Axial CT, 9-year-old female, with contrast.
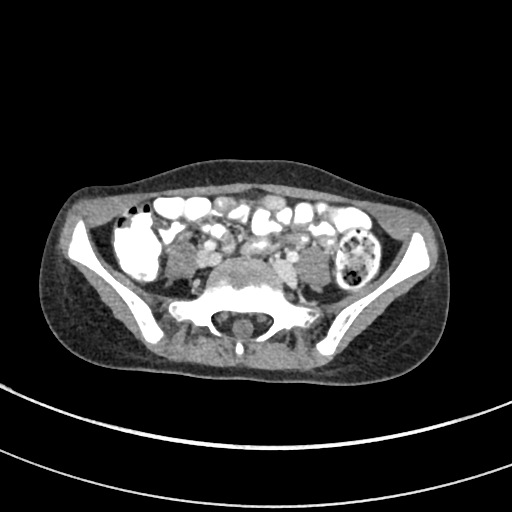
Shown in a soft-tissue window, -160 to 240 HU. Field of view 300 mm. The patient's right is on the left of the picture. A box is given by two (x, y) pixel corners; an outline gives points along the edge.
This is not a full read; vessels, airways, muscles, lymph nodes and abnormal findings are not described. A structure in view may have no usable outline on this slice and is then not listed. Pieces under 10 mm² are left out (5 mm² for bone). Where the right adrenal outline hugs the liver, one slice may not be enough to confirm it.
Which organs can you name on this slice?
Small intestine and large intestine.
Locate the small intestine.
Outline (267, 194) (282, 196) (289, 208) (301, 200) (354, 206) (364, 212) (372, 224) (371, 227) (355, 225) (346, 229) (339, 236) (334, 255) (311, 244) (284, 246) (268, 255) (224, 255) (218, 241) (201, 232) (189, 239) (166, 244) (156, 225) (153, 201) (157, 197) (206, 197) (211, 202) (218, 196) (263, 197); about 33.2 cm² on this slice.
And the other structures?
- Large intestine: outline (147, 200) (151, 202) (155, 228) (162, 244) (163, 270) (157, 279) (151, 283) (143, 284) (131, 279) (118, 266) (111, 245) (111, 229) (119, 215) (132, 206); (335, 227)-(381, 290); about 19.5 cm² on this slice
- Skeleton: outline (79, 222) (83, 224) (91, 249) (101, 266) (115, 280) (133, 292) (149, 308) (156, 324) (162, 332) (161, 337) (157, 341) (150, 342) (144, 337) (129, 306) (106, 280) (86, 265) (71, 258) (68, 254) (74, 229); outline (223, 283) (236, 290) (247, 286) (266, 285) (278, 290) (290, 304) (306, 308) (311, 319) (301, 325) (282, 328) (266, 339) (260, 340) (259, 338) (273, 324) (273, 318) (264, 312) (227, 309) (217, 311) (210, 318) (217, 333) (212, 332) (205, 325) (197, 325) (189, 319) (181, 319) (171, 313) (172, 303) (196, 300) (208, 289); (236, 344)-(242, 353); outline (415, 233) (419, 234) (423, 239) (429, 259) (427, 267) (399, 281) (375, 297) (354, 318) (333, 352) (328, 355) (321, 353) (317, 345) (326, 337) (336, 317) (345, 308) (378, 288) (395, 271)
- Outer skin contour: outline (227, 158) (308, 164) (372, 190) (414, 202) (431, 215) (447, 253) (449, 304) (438, 342) (417, 366) (392, 379) (365, 385) (207, 379) (102, 367) (82, 359) (60, 342) (42, 311) (39, 275) (48, 234) (67, 199) (88, 186) (132, 182) (179, 166)